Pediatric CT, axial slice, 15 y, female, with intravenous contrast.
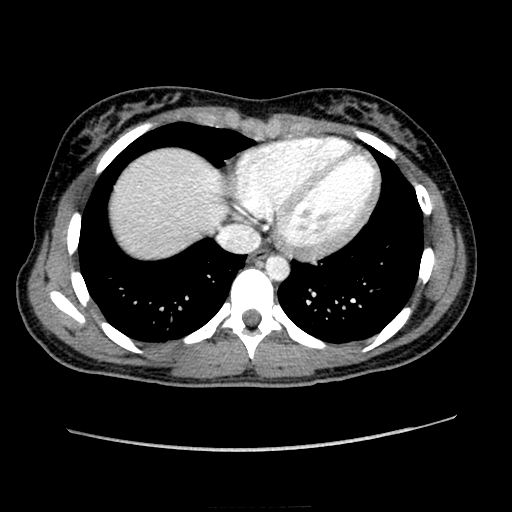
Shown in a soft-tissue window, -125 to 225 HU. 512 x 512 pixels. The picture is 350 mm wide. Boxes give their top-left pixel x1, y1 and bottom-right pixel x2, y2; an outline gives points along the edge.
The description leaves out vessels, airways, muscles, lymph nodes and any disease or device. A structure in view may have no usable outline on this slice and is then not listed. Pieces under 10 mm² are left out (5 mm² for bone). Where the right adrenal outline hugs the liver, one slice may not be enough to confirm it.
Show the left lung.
Outline [372, 150, 388, 158, 415, 193, 421, 211, 421, 256, 417, 276, 406, 301, 378, 331, 366, 337, 328, 341, 312, 331, 309, 333, 288, 316, 278, 298, 278, 289, 292, 273, 294, 261, 321, 268, 326, 264, 326, 258, 346, 247, 370, 221, 382, 193, 382, 170] with a hole [364, 275, 368, 283, 366, 286, 356, 281] with a hole [380, 286, 380, 290, 367, 292, 369, 287] with a hole [309, 287, 318, 294, 307, 306, 302, 298, 308, 296] with a hole [351, 297, 355, 297, 363, 307, 360, 309, 351, 304] with a hole [342, 303, 348, 306, 344, 312, 339, 307]; about 61.1 cm² on this slice.
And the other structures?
- Spinal canal: x1=242 y1=309 x2=260 y2=325
- Right lung: outline [177, 122, 230, 130, 252, 143, 223, 158, 218, 165, 205, 155, 181, 145, 161, 145, 136, 155, 121, 168, 107, 195, 104, 219, 109, 236, 124, 256, 143, 264, 169, 260, 203, 240, 210, 240, 225, 252, 244, 259, 242, 266, 233, 274, 223, 302, 202, 325, 178, 337, 168, 334, 163, 339, 139, 339, 115, 327, 88, 290, 80, 264, 82, 217, 96, 183, 113, 160, 145, 134] with a hole [174, 300, 184, 307, 180, 312, 175, 307] with a hole [170, 309, 174, 320, 170, 330, 165, 332]; about 71.4 cm² on this slice
- Heart: outline [313, 136, 340, 138, 365, 150, 377, 165, 379, 188, 367, 219, 351, 238, 319, 257, 296, 259, 276, 250, 234, 216, 227, 198, 227, 180, 234, 162, 248, 150, 271, 142]; about 67.8 cm² on this slice
- Esophagus: x1=248 y1=248 x2=269 y2=262
- Right breast: outline [168, 90, 179, 90, 182, 94, 177, 101, 169, 105, 134, 116, 117, 133, 81, 161, 75, 163, 70, 160, 68, 154, 70, 141, 90, 118, 114, 104, 134, 100, 151, 92]; about 12.9 cm² on this slice
- Left breast: outline [330, 93, 337, 95, 352, 94, 365, 100, 377, 102, 423, 139, 431, 149, 433, 157, 426, 161, 419, 159, 404, 146, 394, 142, 384, 132, 372, 125, 347, 121, 329, 114, 309, 113, 306, 110, 307, 106, 324, 100]; about 13.2 cm² on this slice
- Liver: outline [161, 149, 184, 150, 211, 165, 223, 184, 227, 216, 221, 224, 171, 255, 139, 259, 126, 252, 116, 240, 109, 221, 110, 202, 127, 167, 140, 157]; about 46.7 cm² on this slice
- Skeleton: outline [53, 291, 59, 292, 65, 297, 83, 316, 84, 321, 79, 322, 62, 311, 53, 302, 50, 296, 51, 292]; x1=67 y1=214 x2=80 y2=253; x1=71 y1=272 x2=88 y2=305; outline [147, 124, 149, 126, 141, 134, 122, 149, 106, 166, 100, 171, 97, 171, 97, 167, 100, 160, 111, 146, 128, 132]; outline [103, 323, 110, 325, 126, 336, 139, 350, 139, 352, 134, 352, 126, 349, 112, 340, 103, 330]; outline [248, 269, 258, 270, 267, 277, 272, 286, 273, 304, 278, 305, 298, 328, 319, 340, 324, 345, 323, 347, 316, 348, 301, 344, 293, 339, 286, 327, 279, 322, 280, 328, 271, 330, 260, 340, 251, 358, 239, 336, 231, 327, 223, 325, 230, 314, 216, 326, 209, 337, 186, 343, 185, 338, 204, 326, 224, 304, 231, 304, 232, 286, 236, 278] with a hole [250, 308, 256, 309, 262, 318, 258, 326, 261, 333, 253, 336, 242, 332, 244, 327, 242, 314]; outline [357, 132, 364, 132, 381, 140, 393, 150, 395, 156, 392, 158, 365, 142, 357, 135]; outline [406, 308, 408, 308, 410, 311, 402, 326, 380, 344, 364, 351, 363, 350, 375, 340, 382, 330, 401, 311]; x1=416 y1=185 x2=431 y2=213; x1=419 y1=248 x2=434 y2=282
- Outer skin contour: outline [151, 86, 186, 86, 244, 98, 275, 98, 317, 88, 348, 88, 378, 96, 402, 110, 441, 151, 473, 227, 477, 253, 475, 284, 467, 308, 453, 330, 430, 351, 404, 365, 301, 387, 176, 387, 78, 371, 50, 356, 24, 325, 18, 309, 16, 282, 32, 245, 36, 205, 52, 159, 67, 128, 87, 108, 114, 94]